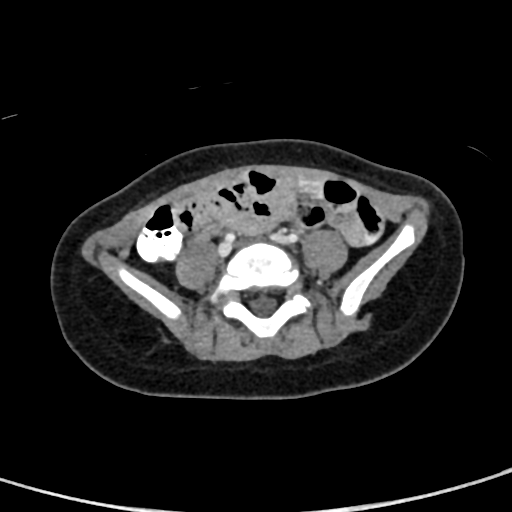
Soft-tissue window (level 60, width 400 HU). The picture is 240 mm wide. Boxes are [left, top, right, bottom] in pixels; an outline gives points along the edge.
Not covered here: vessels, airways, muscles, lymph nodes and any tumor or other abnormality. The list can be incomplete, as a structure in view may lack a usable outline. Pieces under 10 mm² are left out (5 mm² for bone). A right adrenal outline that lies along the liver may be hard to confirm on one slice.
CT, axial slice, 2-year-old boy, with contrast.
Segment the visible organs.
- Small intestine: outline 249,169 317,176 323,179 322,193 315,199 299,200 288,220 258,236 227,230 210,239 201,239 188,235 179,227 174,205 176,200
- Large intestine: [136, 202, 185, 263]; outline 329,178 342,179 351,183 379,208 385,219 385,227 381,237 375,243 355,247 348,244 340,232 331,226 321,225 314,229 302,229 292,222 292,215 298,202 320,198 323,195 324,182
- Skeleton: outline 121,269 124,269 131,274 144,287 158,292 173,303 180,311 178,315 174,318 167,316 146,297 129,286 121,278 119,274 119,271; outline 257,244 275,246 283,251 291,264 289,270 297,270 295,280 285,286 275,284 264,286 251,285 242,289 218,291 222,278 228,272 227,267 230,261 242,249; outline 297,294 303,296 309,302 309,305 305,308 305,311 289,317 272,336 260,337 241,320 236,317 229,317 223,312 224,307 229,302 235,301 241,304 254,316 258,318 269,318 284,303 288,300 291,300; outline 406,225 409,225 413,228 413,242 389,259 375,273 363,292 357,308 351,314 345,314 341,309 341,305 348,286 386,252
- Outer skin contour: outline 268,138 297,138 340,148 420,176 449,199 463,232 463,280 453,310 439,334 408,365 378,381 295,399 160,397 125,389 95,373 66,342 52,303 50,270 66,229 87,208 177,154 210,144